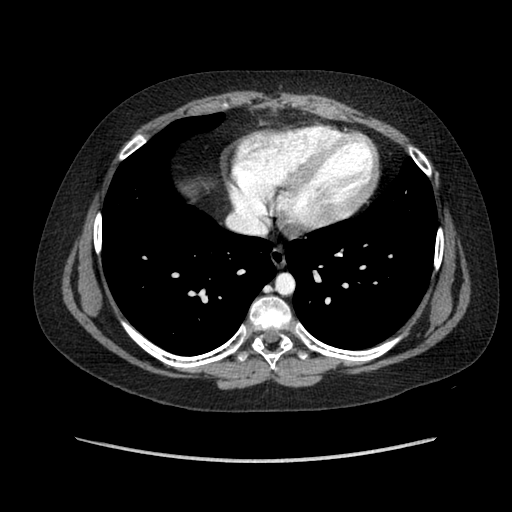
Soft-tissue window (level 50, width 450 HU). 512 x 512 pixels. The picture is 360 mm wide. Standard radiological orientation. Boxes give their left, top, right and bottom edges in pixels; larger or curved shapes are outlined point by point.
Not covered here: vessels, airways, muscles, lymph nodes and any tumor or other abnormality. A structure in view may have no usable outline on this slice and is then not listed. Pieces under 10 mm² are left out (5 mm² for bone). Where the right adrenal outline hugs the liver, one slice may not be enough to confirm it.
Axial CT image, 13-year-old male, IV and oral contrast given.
Outlined structures:
Right lung: outline (218, 113) (223, 118) (216, 126) (193, 133) (177, 144) (167, 162) (167, 178) (178, 202) (194, 206) (229, 232) (268, 241) (271, 244) (269, 259) (275, 267) (275, 274) (251, 301) (243, 320) (228, 339) (203, 353) (180, 355) (149, 339) (118, 306) (102, 265) (102, 208) (116, 170) (131, 154) (176, 120) with a hole (241, 267) (246, 272) (237, 276) (235, 272) with a hole (173, 271) (178, 271) (180, 276) (172, 278) (169, 274) with a hole (202, 287) (208, 294) (206, 304) (196, 296) (187, 295) (190, 289) (198, 291)
Liver: outline (190, 178) (209, 178) (215, 182) (215, 187) (193, 205) (187, 204) (179, 195) (174, 186) (174, 182)
Heart: outline (317, 124) (341, 131) (361, 132) (376, 144) (380, 175) (367, 201) (344, 219) (300, 233) (250, 236) (229, 229) (226, 219) (232, 208) (232, 197) (223, 160) (231, 145) (262, 130)
Spinal canal: outline (270, 329) (274, 329) (279, 334) (281, 338) (281, 342) (279, 344) (271, 346) (264, 343) (264, 335)
Esophagus: outline (274, 249) (282, 250) (284, 255) (283, 267) (278, 267) (273, 261) (271, 257) (271, 252)
Left lung: outline (407, 158) (427, 177) (437, 213) (433, 264) (425, 292) (406, 320) (381, 341) (359, 349) (325, 343) (315, 337) (296, 314) (292, 302) (296, 279) (288, 268) (286, 248) (293, 240) (304, 240) (315, 230) (358, 218) (395, 179) with a hole (341, 247) (344, 255) (335, 258) (333, 255) with a hole (313, 269) (322, 276) (320, 284) (313, 280) with a hole (343, 281) (350, 285) (347, 289) (341, 286) with a hole (327, 295) (332, 298) (328, 306) (323, 302)
Skeleton: outline (98, 214) (101, 217) (101, 246) (99, 250) (96, 251) (94, 245) (94, 222); outline (139, 135) (145, 141) (128, 155) (121, 158) (120, 153) (122, 150) (129, 142); outline (124, 325) (130, 327) (158, 348) (175, 356) (182, 357) (199, 356) (218, 348) (227, 342) (241, 326) (244, 326) (249, 331) (249, 335) (233, 352) (222, 358) (206, 364) (184, 368) (165, 363) (146, 351) (132, 338); outline (269, 296) (273, 296) (281, 300) (289, 310) (289, 320) (285, 323) (282, 323) (279, 327) (271, 325) (264, 328) (260, 324) (256, 325) (250, 318) (252, 306) (260, 299) (267, 298); outline (256, 338) (259, 338) (261, 340) (263, 345) (263, 348) (261, 350) (265, 354) (276, 354) (282, 352) (275, 361) (275, 368) (273, 369) (264, 356) (255, 350) (253, 347) (252, 345); left=281, top=336, right=291, bottom=351; outline (298, 323) (315, 339) (328, 346) (338, 348) (341, 350) (365, 351) (376, 348) (394, 340) (395, 342) (390, 348) (377, 357) (363, 361) (345, 360) (341, 358) (327, 356) (307, 346) (296, 331) (296, 325); outline (410, 148) (417, 150) (425, 157) (431, 170) (429, 174) (427, 174) (414, 160) (410, 153); outline (440, 229) (443, 236) (443, 250) (441, 261) (437, 268) (434, 262) (434, 258) (436, 237)
Outer skin contour: outline (215, 70) (330, 70) (357, 74) (397, 86) (435, 113) (456, 141) (477, 182) (495, 250) (499, 284) (497, 320) (487, 346) (470, 365) (445, 379) (357, 407) (254, 413) (192, 411) (157, 403) (109, 385) (77, 367) (49, 341) (34, 306) (34, 268) (50, 208) (76, 154) (97, 125) (132, 95) (170, 78)